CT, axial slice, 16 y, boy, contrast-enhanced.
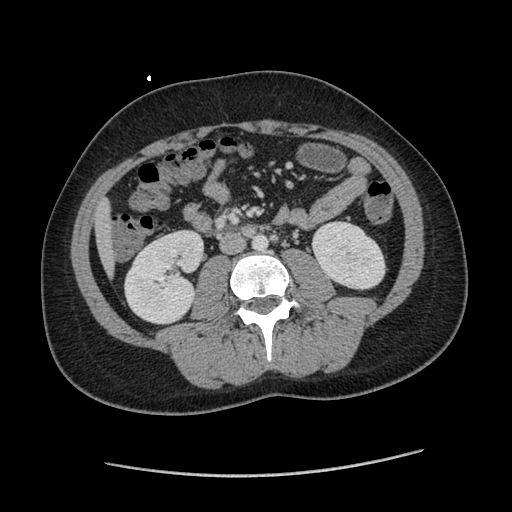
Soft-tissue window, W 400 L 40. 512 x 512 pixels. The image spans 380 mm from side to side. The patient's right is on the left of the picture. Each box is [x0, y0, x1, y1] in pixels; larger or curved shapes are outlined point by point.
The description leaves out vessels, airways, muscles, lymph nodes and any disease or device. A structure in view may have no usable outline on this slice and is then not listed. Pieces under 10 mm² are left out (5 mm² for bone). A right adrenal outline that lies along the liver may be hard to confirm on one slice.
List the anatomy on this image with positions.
The liver is at [94, 197, 114, 278]; about 6.3 cm² on this slice. Large intestine: [112, 211, 155, 263]; [363, 180, 393, 223]; about 15.1 cm² on this slice. Right kidney at outline 177,231 195,232 202,240 203,253 198,265 182,276 192,284 193,296 188,308 178,319 165,323 151,322 138,315 130,306 125,291 126,276 133,261 145,247; about 28.9 cm² on this slice. Small intestine: outline 221,136 233,136 250,144 254,149 253,154 246,158 234,153 220,174 219,177 230,190 226,202 219,204 203,193 206,176 221,153 217,151 208,159 205,173 200,178 184,185 173,183 170,186 168,206 156,206 140,212 130,205 130,196 139,183 138,166 142,162 155,162 165,154 191,147 201,139 215,139; [182, 202, 213, 236]; outline 309,142 332,146 339,150 346,159 358,156 367,160 371,164 367,178 358,194 346,208 310,230 305,230 292,223 278,225 274,221 282,206 307,211 351,176 347,170 337,174 326,173 303,165 298,159 298,150 303,144; about 50.1 cm² on this slice. The duodenum is at [223, 223, 259, 233]; about 1.6 cm² on this slice. Left kidney at outline 331,222 349,224 376,243 384,262 383,275 376,284 366,288 349,287 334,281 323,271 313,250 313,239 321,226; about 19.9 cm² on this slice. Skeleton at [230, 255, 289, 299]; outline 284,300 288,302 294,301 295,303 289,308 288,316 286,318 278,319 273,325 271,331 271,358 269,360 267,358 266,344 261,328 254,322 250,324 244,323 237,312 238,310 243,308 245,310 254,311 256,313 265,315 276,308. The outer skin contour is at outline 258,70 303,74 342,89 379,115 431,165 449,194 465,250 467,299 459,327 441,354 418,372 387,387 353,397 304,399 273,396 192,415 139,413 97,401 77,389 62,374 46,338 40,266 44,235 54,205 90,141 111,117 133,100 153,89 177,82.